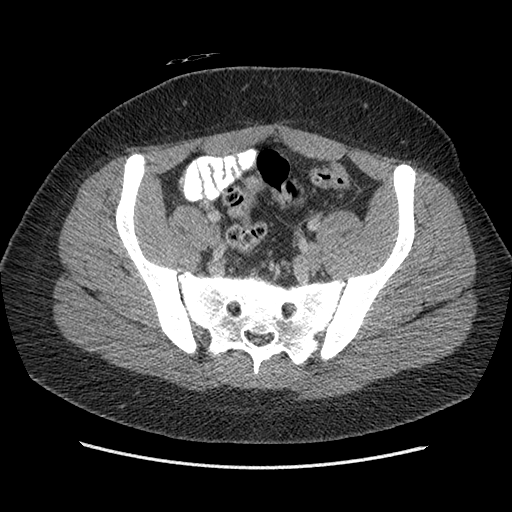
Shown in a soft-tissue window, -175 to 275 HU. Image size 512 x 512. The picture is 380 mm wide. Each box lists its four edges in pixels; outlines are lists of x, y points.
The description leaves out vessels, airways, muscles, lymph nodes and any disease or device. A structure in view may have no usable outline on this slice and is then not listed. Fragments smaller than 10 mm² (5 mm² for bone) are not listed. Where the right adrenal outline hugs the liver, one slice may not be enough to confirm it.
Transverse CT slice, 14 y, girl, IV and oral contrast given.
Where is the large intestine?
Outline (263, 143) (274, 148) (286, 161) (289, 176) (298, 191) (298, 198) (293, 205) (288, 206) (282, 204) (269, 189) (254, 188) (251, 191) (250, 220) (253, 224) (265, 221) (268, 223) (268, 228) (249, 251) (241, 253) (228, 241) (229, 216) (224, 194) (226, 189) (240, 181) (252, 168) (258, 149); left=309, top=162, right=349, bottom=189.
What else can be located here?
Small intestine: outline (246, 150) (255, 151) (251, 164) (217, 199) (213, 201) (190, 201) (178, 189) (178, 180) (181, 173) (196, 159) (202, 156) (230, 156)
Skeleton: outline (134, 154) (139, 154) (144, 160) (133, 217) (138, 245) (148, 261) (175, 270) (177, 277) (186, 271) (206, 278) (219, 274) (232, 280) (251, 278) (290, 290) (335, 280) (346, 284) (349, 277) (373, 273) (385, 263) (397, 241) (399, 212) (393, 173) (402, 164) (415, 172) (413, 241) (403, 261) (377, 293) (370, 306) (373, 308) (366, 312) (355, 336) (330, 358) (324, 359) (321, 355) (326, 332) (319, 330) (312, 336) (317, 343) (316, 349) (301, 363) (296, 364) (282, 350) (262, 360) (255, 373) (254, 361) (245, 350) (231, 347) (217, 353) (212, 351) (210, 331) (189, 315) (196, 346) (192, 353) (188, 353) (162, 330) (148, 287) (117, 232) (116, 211) (125, 164) with a hole (179, 282) (184, 295) (185, 307) (179, 298) with a hole (233, 300) (240, 304) (242, 312) (229, 318) (225, 306) with a hole (284, 302) (291, 302) (297, 308) (287, 318) (281, 315) with a hole (246, 329) (258, 335) (273, 332) (274, 339) (267, 345) (255, 346) (245, 338) (243, 332)
Outer skin contour: outline (231, 66) (324, 68) (358, 74) (389, 87) (414, 103) (448, 135) (471, 189) (511, 253) (510, 292) (499, 332) (479, 379) (464, 399) (391, 429) (334, 441) (206, 443) (149, 433) (101, 418) (54, 395) (32, 377) (18, 349) (2, 297) (0, 258) (43, 180) (72, 144) (118, 105) (174, 76)